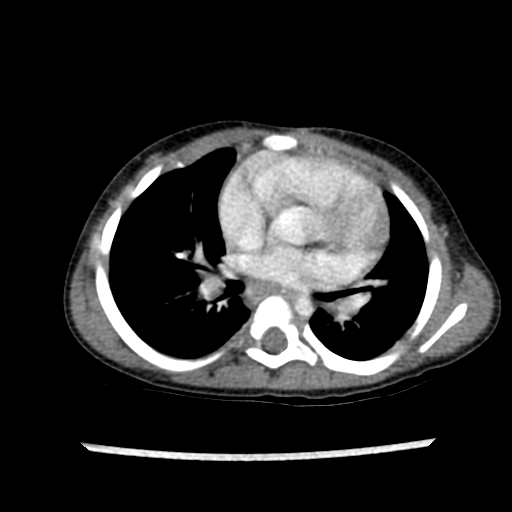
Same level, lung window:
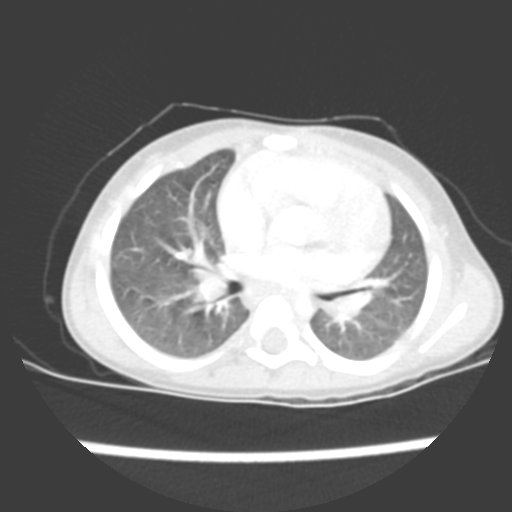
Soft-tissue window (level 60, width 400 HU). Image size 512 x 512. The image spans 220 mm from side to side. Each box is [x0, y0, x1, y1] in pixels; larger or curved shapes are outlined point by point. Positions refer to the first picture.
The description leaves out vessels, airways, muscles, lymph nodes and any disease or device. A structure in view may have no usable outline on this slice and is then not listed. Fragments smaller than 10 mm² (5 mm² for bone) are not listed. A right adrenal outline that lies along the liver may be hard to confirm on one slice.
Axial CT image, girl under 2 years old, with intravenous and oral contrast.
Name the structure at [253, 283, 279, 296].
Esophagus.
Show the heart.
Outline 261,150 326,156 347,164 374,182 383,196 390,222 389,244 380,262 354,281 323,292 284,287 240,273 228,259 226,240 219,226 219,194 235,166.
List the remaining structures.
Spinal canal: [261, 327, 287, 354]
Right lung: outline 222,148 235,152 235,160 221,184 216,202 224,252 216,263 212,263 204,253 202,242 196,240 192,249 182,249 174,255 196,266 194,271 199,280 196,298 204,303 206,311 213,308 219,312 228,306 228,298 224,295 227,283 236,280 243,286 239,296 249,315 214,350 197,357 178,357 147,343 122,314 110,285 112,242 120,220 131,204 159,177 185,168
Left lung: outline 388,194 405,209 421,236 427,261 425,291 413,321 390,346 367,359 353,359 327,347 312,329 310,320 320,309 342,331 347,324 359,328 357,316 363,307 389,283 388,277 370,276 392,236 386,200
Right breast: outline 216,122 249,123 254,124 255,127 231,129 208,135 188,143 153,162 123,191 92,237 89,238 84,233 84,228 105,189 116,174 130,161 164,139 198,126
Left breast: outline 313,128 331,129 363,136 385,144 408,157 428,175 445,198 461,230 459,244 451,248 444,244 427,200 417,186 400,169 367,151 314,133 311,131
Bones: outline 98,266 102,268 105,274 113,301 121,316 132,331 151,349 162,356 178,361 196,363 215,357 214,359 191,369 172,370 155,364 137,353 117,332 102,307 96,289; [101, 208, 120, 252]; outline 158,166 160,168 158,175 140,193 134,196 132,195 131,192 137,186 141,179 148,172 155,169; outline 270,296 279,296 288,305 291,316 288,322 296,328 299,341 316,355 315,362 312,365 302,359 291,359 277,367 270,367 248,354 247,350 254,348 270,355 278,355 288,345 285,333 276,325 268,327 259,338 255,338 251,334 251,326 254,322 254,316 258,307; [265, 135, 296, 150]; outline 306,325 309,327 313,335 329,351 342,358 352,361 363,362 391,356 392,360 383,369 375,373 365,375 331,369 324,364 322,357 303,335 304,327; outline 394,186 400,189 411,200 421,214 428,231 427,238 425,238 414,218 394,192; outline 435,259 437,259 439,262 441,268 441,281 439,291 430,316 419,332 414,335 413,332 419,323 418,318 427,290 430,267; outline 460,304 466,305 464,315 449,327 429,347 422,352 420,351 421,346 433,336 455,308
Skin surface: outline 222,120 341,128 371,136 408,154 441,187 495,281 500,307 491,334 462,359 424,375 375,391 333,399 272,396 224,401 188,397 129,377 91,355 72,333 64,311 66,272 90,211 116,173 141,150 185,128